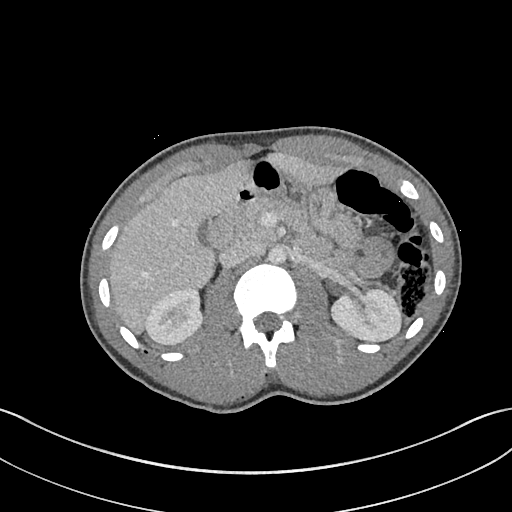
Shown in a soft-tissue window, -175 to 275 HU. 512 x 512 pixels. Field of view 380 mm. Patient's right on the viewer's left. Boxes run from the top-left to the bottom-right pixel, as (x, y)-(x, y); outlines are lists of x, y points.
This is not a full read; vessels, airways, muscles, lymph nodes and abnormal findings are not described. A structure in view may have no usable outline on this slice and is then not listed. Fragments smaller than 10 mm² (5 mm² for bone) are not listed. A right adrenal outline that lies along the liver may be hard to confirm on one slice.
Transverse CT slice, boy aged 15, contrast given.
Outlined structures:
- Spinal canal: (257, 311)-(278, 330)
- Liver: outline (239, 160) (247, 163) (247, 175) (232, 190) (227, 205) (219, 212) (202, 216) (195, 224) (196, 243) (211, 252) (214, 258) (209, 279) (202, 286) (175, 288) (159, 296) (150, 305) (141, 332) (134, 332) (118, 314) (111, 289) (112, 255) (121, 231) (141, 208) (173, 181) (184, 176) (214, 172); outline (271, 152) (289, 154) (314, 164) (331, 167) (342, 167) (343, 169) (327, 183) (308, 184) (292, 177) (278, 167) (268, 156) (268, 154)
- Gallbladder: (195, 216)-(212, 250)
- Stomach: outline (264, 157) (284, 174) (302, 184) (328, 188) (338, 208) (348, 214) (359, 229) (362, 237) (360, 245) (356, 249) (344, 247) (316, 228) (295, 205) (262, 193) (248, 185) (246, 181) (250, 176) (251, 163)
- Pancreas: outline (261, 197) (274, 198) (291, 206) (316, 235) (323, 236) (332, 241) (333, 250) (331, 254) (320, 260) (309, 257) (299, 244) (292, 229) (278, 214) (269, 210) (261, 213) (258, 223) (275, 232) (276, 242) (268, 243) (247, 236) (238, 225) (238, 215) (245, 205)
- Duodenum: outline (242, 182) (256, 191) (259, 195) (256, 198) (248, 201) (240, 209) (236, 216) (236, 225) (241, 232) (241, 235) (223, 248) (216, 249) (213, 247) (210, 237) (214, 219) (229, 205) (234, 190)
- Small intestine: (322, 235)-(395, 282)
- Large intestine: outline (347, 168) (358, 168) (375, 174) (410, 206) (417, 219) (426, 245) (431, 280) (423, 305) (407, 323) (398, 302) (396, 285) (397, 247) (401, 236) (383, 221) (361, 216) (338, 202) (333, 182)
- Right kidney: (146, 289)-(202, 345)
- Left kidney: outline (369, 289) (381, 289) (386, 292) (397, 304) (401, 315) (399, 331) (383, 341) (370, 342) (352, 336) (340, 327) (330, 314) (333, 303) (340, 296) (361, 296)
- Bones: (98, 279)-(110, 306); (102, 226)-(117, 249); outline (121, 327) (126, 328) (133, 334) (138, 343) (138, 346) (136, 348) (130, 345) (123, 338) (120, 333); (162, 352)-(182, 361); outline (261, 264) (274, 265) (285, 270) (293, 282) (296, 293) (295, 303) (290, 309) (280, 314) (269, 310) (263, 311) (252, 320) (254, 327) (268, 341) (282, 326) (284, 320) (291, 324) (293, 340) (278, 344) (273, 367) (266, 365) (265, 355) (257, 343) (253, 342) (245, 347) (240, 330) (242, 315) (234, 299) (234, 291) (240, 278) (248, 270); (358, 344)-(379, 352); (400, 180)-(418, 198); outline (418, 318) (422, 319) (422, 325) (420, 329) (413, 336) (407, 338) (406, 332); (430, 222)-(443, 242); (434, 271)-(445, 294)
- Skin surface: outline (297, 126) (335, 128) (367, 138) (402, 158) (435, 190) (455, 227) (461, 256) (459, 287) (445, 323) (402, 373) (380, 389) (354, 401) (321, 405) (274, 395) (239, 411) (219, 413) (187, 405) (154, 391) (113, 361) (86, 319) (80, 272) (84, 247) (95, 219) (131, 173) (174, 144) (208, 134)